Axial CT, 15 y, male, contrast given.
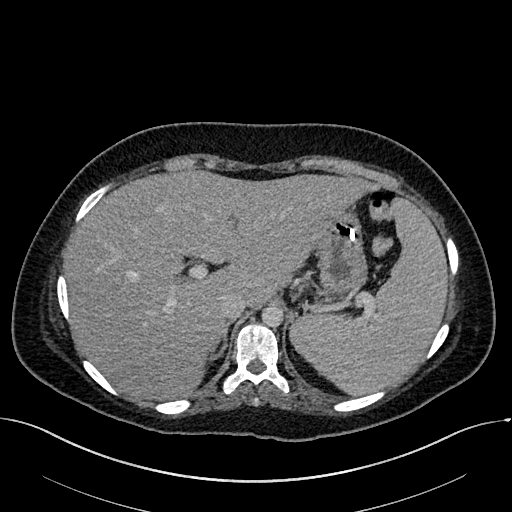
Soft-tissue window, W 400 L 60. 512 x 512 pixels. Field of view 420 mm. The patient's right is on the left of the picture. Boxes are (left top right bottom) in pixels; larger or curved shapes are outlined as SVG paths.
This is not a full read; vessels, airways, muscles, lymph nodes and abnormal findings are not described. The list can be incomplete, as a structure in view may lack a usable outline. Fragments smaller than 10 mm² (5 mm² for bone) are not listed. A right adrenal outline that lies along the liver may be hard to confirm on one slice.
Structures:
[{"structure": "spinal canal", "location": ["(246 360 265 374)"]},
{"structure": "liver", "location": ["outline M194 170L254 183L315 174L368 180L379 184V187L355 199L321 232L303 262L270 299L250 307L237 293L219 296L223 323L211 343L205 372L195 390L169 400L134 397L117 390L76 349L70 324L64 248L83 218L119 188L149 176Z with a hole M192 254L212 264L236 260L239 266L221 268L204 280L190 279L181 276L179 271L182 259Z"], "area": "278.0 cm²"},
{"structure": "spleen", "location": ["outline M395 197L412 202L439 236L447 274L445 306L429 348L411 375L388 389L354 395L324 376L296 349L289 333L294 321L307 315L338 316L359 328L370 323L376 310V296L390 278L402 251L391 207Z"], "area": "97.6 cm²"},
{"structure": "stomach", "location": ["outline M346 211L355 214L360 221L367 263V278L364 284L352 288L345 295L328 297L320 283V265L314 244L329 225Z"], "area": "22.8 cm²"},
{"structure": "large intestine", "location": ["(368 190 393 221)", "(372 232 393 259)"], "area": "7.2 cm²"},
{"structure": "right adrenal gland", "location": ["outline M232 318H234L235 320H233L230 323L227 329V335L223 336L220 346L218 350L215 352V346L218 338L226 323Z"], "area": "1.2 cm²"},
{"structure": "bones", "location": ["(57 277 68 317)", "outline M102 188H104V191L99 199L82 217L76 219L80 208L86 199Z", "outline M85 361L89 362L102 375L115 393H112L103 387L87 372L84 367Z", "(156 400 188 414)", "outline M246 326H262L273 334L277 345L275 365L277 372L286 381L288 391L285 392L270 379L266 378L256 384L246 378L229 393L224 391V383L238 368L236 360L238 352L237 338L241 330Z with a hole M255 356H260L267 366V368L258 375L250 373L245 368L248 361Z", "outline M379 392L383 394L375 401L363 407L348 411H340L335 408V406L343 402L362 398Z", "outline M444 325H446L448 328L447 334L439 347L428 357L433 341L439 330Z", "(447 240 457 272)"]},
{"structure": "skin surface", "location": ["outline M178 122L341 124L386 136L422 158L461 205L487 263L495 301V331L491 348L481 366L463 382L402 417L362 431L309 441H280L251 435L156 433L97 413L37 379L20 362L14 349L12 306L24 259L40 225L68 183L95 156L137 132Z"]}]